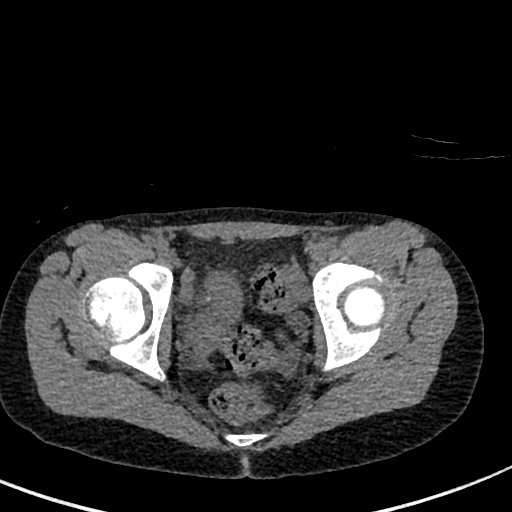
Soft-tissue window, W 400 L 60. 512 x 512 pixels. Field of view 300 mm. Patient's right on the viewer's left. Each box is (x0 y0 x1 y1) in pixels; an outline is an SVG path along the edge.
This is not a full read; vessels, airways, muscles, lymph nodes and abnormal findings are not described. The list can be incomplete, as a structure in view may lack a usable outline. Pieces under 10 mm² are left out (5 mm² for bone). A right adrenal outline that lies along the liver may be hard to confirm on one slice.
Transverse CT slice, girl, 14 years old.
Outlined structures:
[{"structure": "large intestine", "location": ["outline M263 259H280L291 264L299 291L297 299L311 323L306 352L296 375L291 380H284L270 371L245 377L230 375L221 367L219 349L208 358L216 372L205 373L193 355V319L197 311H206L226 325L246 321L262 330L264 338L271 341L274 329L279 326L290 343L296 340L294 333L278 316L255 310L246 303L251 271Z", "outline M261 401L271 404L275 408V410L270 415L262 417L254 422H251L250 418Z"]},
{"structure": "rectum", "location": ["outline M225 382L247 383L255 386L261 392V398L255 409L248 419L240 426L228 425L221 422L214 416L208 407L207 399L210 392L217 385Z"]},
{"structure": "uterus and cervix", "location": ["outline M215 270H223L227 272L235 279L239 286L243 298V306L241 316L236 322H225L216 313L205 293L203 286L204 278L209 271Z"]},
{"structure": "right femoral head", "location": ["outline M109 277L124 278L137 287L145 315L140 329L131 337L120 341H109L97 336L88 325L83 312V299L86 292L96 282Z"]},
{"structure": "left femoral head", "location": ["outline M359 287L373 288L378 291L383 297L384 311L381 318L374 324L366 326L357 325L350 320L344 310V301L346 297L352 290Z"]},
{"structure": "other bones", "location": ["outline M141 263L166 267L172 276L169 299L159 329L156 347L158 365L164 376L162 379L154 377L110 353L113 346L129 343L146 332L151 325L153 307L150 295L140 283L129 275V271Z", "outline M248 434L265 435L260 439H257L247 445H237L227 439L226 437L228 435Z", "outline M339 262L365 268L374 274L372 277L347 285L337 295L335 306L346 324V329L351 334L379 328V335L369 349L357 359L325 369L327 342L314 299L313 281L321 269Z"]},
{"structure": "skin surface", "location": ["outline M223 206L385 214L415 222L442 239L462 262L473 282L483 322L481 369L471 398L460 416L427 443L390 459L313 475L228 480L162 473L86 457L43 442L1 410V300L25 259L41 242L59 230L85 220Z"]}]